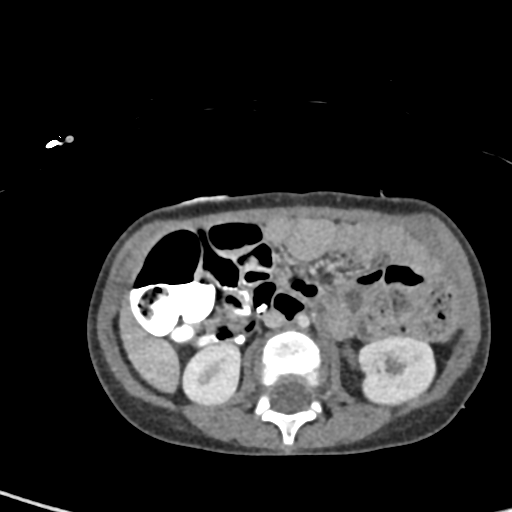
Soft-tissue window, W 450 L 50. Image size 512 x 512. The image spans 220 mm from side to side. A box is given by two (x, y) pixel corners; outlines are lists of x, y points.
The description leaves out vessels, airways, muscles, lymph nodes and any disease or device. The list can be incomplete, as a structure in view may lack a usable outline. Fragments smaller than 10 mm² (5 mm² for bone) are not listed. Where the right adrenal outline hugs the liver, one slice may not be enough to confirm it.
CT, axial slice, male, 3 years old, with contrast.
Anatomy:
- Liver: outline (125, 299) (128, 301) (129, 312) (137, 325) (146, 333) (167, 343) (173, 349) (178, 364) (177, 385) (173, 392) (162, 391) (150, 384) (140, 375) (130, 361) (119, 331) (120, 309)
- Small intestine: outline (296, 217) (401, 226) (414, 233) (439, 258) (444, 270) (415, 289) (396, 284) (376, 288) (368, 297) (367, 314) (377, 327) (388, 334) (368, 342) (357, 337) (340, 338) (326, 333) (320, 322) (321, 315) (315, 309) (302, 311) (291, 323) (275, 310) (258, 319) (252, 306) (251, 292) (242, 280) (240, 265) (211, 244) (207, 230) (211, 225) (225, 221)
- Large intestine: outline (192, 226) (203, 227) (211, 246) (230, 257) (240, 268) (241, 283) (250, 293) (257, 323) (242, 345) (213, 342) (189, 348) (149, 333) (131, 312) (130, 284) (148, 247) (173, 229); outline (437, 276) (449, 279) (456, 286) (459, 295) (459, 323) (455, 333) (448, 340) (429, 341) (414, 335) (389, 331) (377, 325) (370, 317) (368, 303) (376, 290) (396, 286) (414, 291)
- Right kidney: outline (220, 343) (233, 344) (239, 350) (240, 363) (237, 386) (233, 395) (222, 403) (216, 405) (196, 403) (190, 400) (182, 389) (184, 369) (191, 358) (199, 351)
- Left kidney: outline (390, 336) (411, 337) (425, 342) (431, 348) (435, 360) (435, 375) (429, 386) (413, 399) (398, 405) (372, 402) (364, 397) (361, 389) (365, 374) (359, 365) (360, 349) (366, 344)
- Bones: outline (263, 396) (267, 397) (269, 403) (268, 408) (270, 410) (286, 415) (295, 414) (301, 411) (307, 411) (311, 408) (313, 402) (317, 402) (319, 404) (320, 411) (316, 413) (313, 419) (305, 421) (296, 430) (293, 436) (293, 441) (290, 444) (286, 444) (284, 443) (282, 431) (280, 428) (272, 421) (263, 420) (261, 415) (256, 413) (258, 403); (262, 331)-(319, 385)
- Skin surface: outline (309, 191) (417, 198) (440, 209) (464, 235) (485, 281) (491, 331) (483, 373) (462, 408) (442, 428) (423, 439) (374, 451) (339, 455) (219, 453) (169, 443) (137, 428) (120, 413) (105, 392) (92, 364) (87, 341) (91, 296) (114, 243) (143, 215) (186, 200) (216, 195)